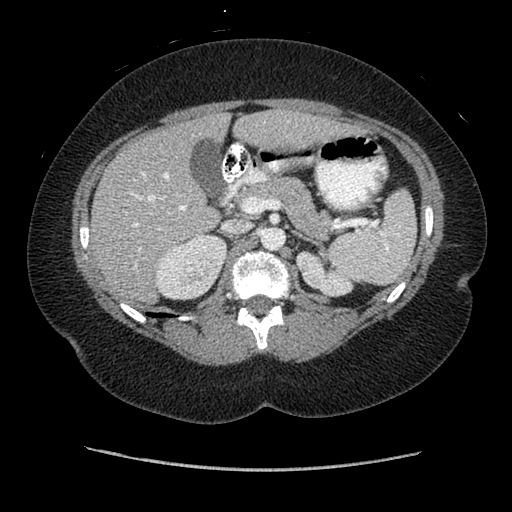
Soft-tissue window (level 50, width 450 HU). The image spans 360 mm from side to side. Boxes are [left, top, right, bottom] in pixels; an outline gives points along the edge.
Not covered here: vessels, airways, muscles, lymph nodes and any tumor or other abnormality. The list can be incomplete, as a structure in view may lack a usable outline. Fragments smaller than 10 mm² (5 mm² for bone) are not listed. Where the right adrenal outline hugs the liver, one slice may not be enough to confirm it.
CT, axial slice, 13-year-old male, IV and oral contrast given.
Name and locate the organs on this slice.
The liver is at outline 218,112 231,114 223,141 210,135 200,136 191,144 187,155 189,177 205,201 221,214 218,222 209,231 173,245 161,256 155,270 158,298 154,303 123,295 102,276 92,248 91,211 104,171 115,156 132,144 166,128; outline 267,109 284,109 311,114 351,124 372,133 350,133 298,146 259,146 239,139 233,134 234,124 240,117. Right kidney at outline 200,235 216,236 225,244 225,256 216,278 209,288 197,297 175,299 162,294 158,289 156,279 161,258 171,248. Gallbladder at [188, 137, 223, 197]. Duodenum: outline 253,156 257,158 259,167 266,175 271,177 270,179 260,183 243,184 237,190 235,195 228,204 221,207 218,206 215,203 215,201 222,195 229,184 236,181 244,173. Right adrenal at [217, 229, 239, 239]. Large bowel at [222, 142, 250, 181]. The pancreas is at outline 285,176 295,177 303,183 311,196 316,212 318,213 322,209 328,212 332,223 328,228 329,237 327,240 316,239 299,230 292,223 280,200 276,197 267,199 258,195 244,197 240,201 240,210 235,204 236,195 247,186 264,184 273,178. Vertebral canal at [247, 295, 270, 312]. The stomach is at outline 350,135 374,139 385,156 388,168 381,189 367,205 357,211 346,213 330,209 318,192 313,167 266,173 259,162 260,148 297,148. Left adrenal at outline 290,230 294,230 315,241 320,242 324,246 324,254 326,259 321,257 319,254 319,247 316,244 296,235. Left kidney: outline 302,251 317,256 321,260 323,269 325,271 334,269 342,274 352,283 351,290 342,295 329,296 317,288 309,285 304,280 302,273 296,263 296,257. The spleen is at outline 400,188 405,188 411,196 416,221 415,242 409,261 390,283 380,285 357,282 331,263 327,250 343,234 363,228 377,229 384,220 383,208 387,197. Bone at [80, 227, 88, 247]; [121, 303, 145, 321]; [179, 316, 188, 319]; [232, 252, 288, 299]; outline 275,306 279,306 283,322 281,324 271,326 268,329 266,337 267,345 263,348 259,348 252,330 246,325 241,325 238,323 237,321 239,312 242,308 245,308 250,315 260,322; [387, 282, 404, 301]; [425, 207, 433, 235]. The body surface (skin) is at outline 229,38 308,42 342,52 377,68 399,83 428,111 454,141 473,173 485,209 487,237 483,258 471,280 472,305 467,326 451,353 428,377 395,397 358,411 328,417 302,417 270,408 215,425 164,417 122,401 97,383 36,303 26,261 30,219 46,172 70,132 94,103 128,72 178,48.